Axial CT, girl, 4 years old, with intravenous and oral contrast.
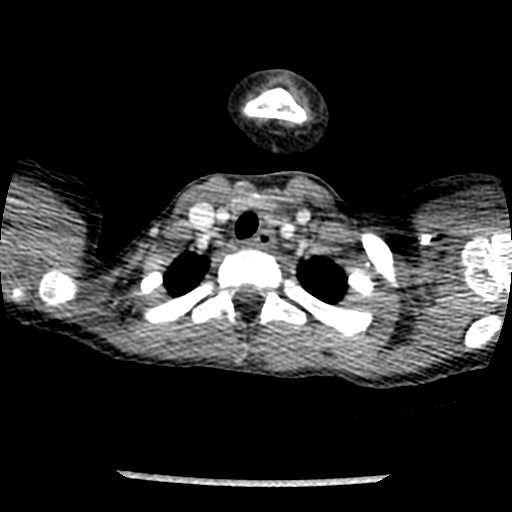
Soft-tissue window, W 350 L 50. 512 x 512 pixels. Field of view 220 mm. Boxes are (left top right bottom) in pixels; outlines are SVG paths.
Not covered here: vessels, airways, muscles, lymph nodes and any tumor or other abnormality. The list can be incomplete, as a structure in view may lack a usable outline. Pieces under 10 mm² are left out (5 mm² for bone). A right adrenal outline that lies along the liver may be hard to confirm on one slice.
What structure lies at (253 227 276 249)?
Esophagus.
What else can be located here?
- Spinal canal: (235 291 262 314)
- Right lung: (164 253 207 295)
- Left lung: (298 257 345 302)
- Bones: (40 270 72 305); (141 271 161 293); outline M208 283H210L212 287L210 292L199 299L187 311L176 319L163 322H152L149 320L147 314L150 310L163 305L171 300L185 296L197 288Z; outline M221 291H224L231 296L230 300L233 306L234 314L231 315L226 309L221 307L218 309V314L216 317H210L205 321L195 322L192 318L194 309L209 299L214 298Z; (218 250 281 288); (245 88 305 122); outline M270 292H274L280 299L302 312L305 315V321L303 323H291L282 319H276L273 314H271L264 321L261 317L262 308Z; outline M286 281H290L295 286L301 288L316 299L330 306L344 310H355L367 313L370 316V320L364 329L350 336L343 335L341 331L326 324L299 302L292 299L285 291L286 286L284 283Z; (349 274 373 295); outline M367 235L375 236L381 240L389 249L391 253L392 262L391 268L393 271L392 279L386 277L379 272L369 258L363 244V238Z; (462 234 510 300); (466 316 499 347)
- Skin surface: outline M268 69L293 72L311 83L321 95L326 106L327 124L305 165L349 201L360 206H377L424 183L459 173L484 174L499 185L510 206L507 211L511 229L510 306L491 353L479 367L420 385L378 389L332 378H279L210 368L148 365L116 359L71 339L30 327L14 318L3 306L0 229L4 210L1 206L21 165L27 162L41 164L68 173L85 184L101 209L105 245L110 249L119 248L194 180L218 173L259 172L270 165V160L240 132L229 111V100L235 87L247 76Z